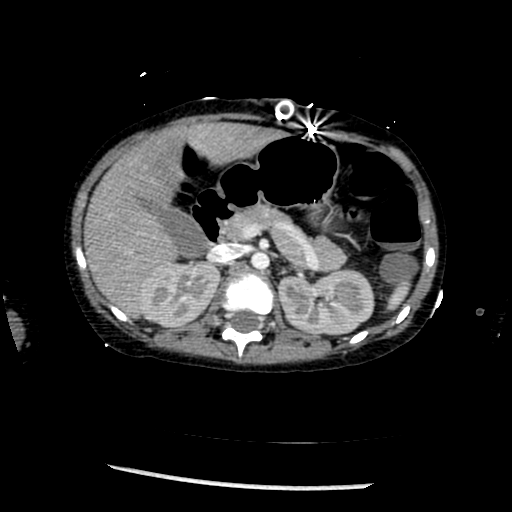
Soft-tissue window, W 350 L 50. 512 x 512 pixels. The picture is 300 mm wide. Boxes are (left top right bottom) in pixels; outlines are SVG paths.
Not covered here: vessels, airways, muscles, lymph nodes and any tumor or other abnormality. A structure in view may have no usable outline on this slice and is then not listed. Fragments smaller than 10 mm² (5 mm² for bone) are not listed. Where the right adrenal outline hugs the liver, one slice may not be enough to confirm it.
Axial CT image, female, 6 years old, IV and oral contrast given.
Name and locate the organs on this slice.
- Liver: outline M193 122L250 124L289 133L267 139L250 157L222 164L202 157L187 141L181 156L183 175L171 198L159 201L135 196L138 204L165 229L176 256L172 260L158 261L144 273L136 288L139 317L133 318L98 290L90 273L83 242L88 205L100 179L142 137L160 128Z
- Gallbladder: outline M139 197L150 202L171 206L187 214L200 228L206 241L211 247L201 257H182L178 252L170 232L153 213L139 202Z
- Right kidney: outline M163 263L207 264L215 267L220 275L217 288L207 306L189 322L175 327H167L147 319L142 314L139 303L142 281L153 268Z
- Large intestine: outline M187 146H189L201 160L204 166V172L199 179V185L193 194L192 202L188 205H180L175 201L180 186L185 178L183 157Z; outline M350 141L369 144L393 157L404 169L405 182L417 196L421 243L411 255L420 268L413 277L392 284L380 275L382 250L368 239L367 228L371 209L388 193L384 191L367 200L355 198L349 193L346 183L352 167L344 159L343 151Z
- Duodenum: outline M207 187H214L221 197L236 211L235 214L226 222L217 242H211L208 239L203 228L189 211L191 204L196 199L197 192Z
- Stomach: outline M291 135L320 139L328 143L338 157V176L331 201L324 219L315 227L308 225L299 205L257 203L242 209L230 202L218 185L219 172L225 166L234 162L252 164L267 143Z
- Pancreas: outline M257 205L271 206L282 211L290 218L291 221L280 219L273 226L277 230L289 232L297 240L304 255L305 265L298 266L290 262L277 246L268 227L259 221L248 222L242 227V234L249 239L248 242L233 241L226 236L225 229L230 220L245 210Z; outline M317 235H323L331 240L346 255L347 259L335 271L328 272L320 270L316 252L307 237Z
- Spinal canal: (231 310 259 332)
- Left kidney: outline M346 269L359 272L368 281L373 294L370 315L353 330L345 333H314L294 326L282 306L279 295L280 281L296 276L313 287L325 276Z
- Small intestine: (345 206 365 221)
- Spleen: outline M411 280H415V283L405 298L395 310L388 311L386 309V305L394 288L400 282H407Z
- Skeleton: (76 249 85 267); (112 307 126 320); outline M228 327L240 333H249L255 330L259 332L262 337L259 340L248 341L243 347L240 355L238 353L237 344L232 339H224L222 336L224 330Z; (225 275 272 314); (350 331 367 343); (396 306 409 322); (426 248 434 266)
- Outer skin contour: outline M4 288L16 290L25 299L35 317L39 329V340L35 350L32 353H23L16 344L8 319L6 306L1 297V290Z; outline M198 98H285L347 112L386 128L413 151L425 169L443 211L447 255L439 304L408 341L370 361L337 369L244 373L127 355L113 349L98 336L74 296L64 263V219L76 179L92 155L123 128Z; (490 307 503 334)